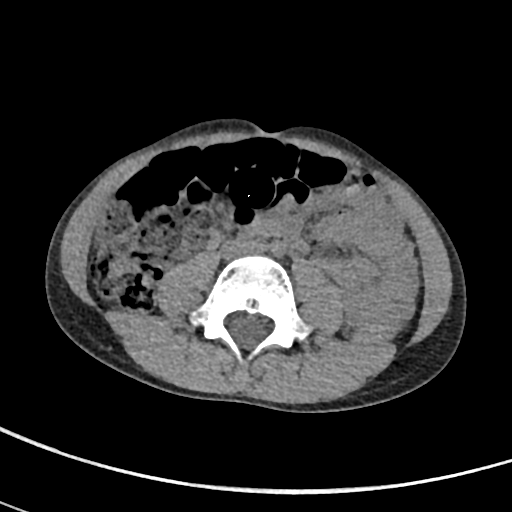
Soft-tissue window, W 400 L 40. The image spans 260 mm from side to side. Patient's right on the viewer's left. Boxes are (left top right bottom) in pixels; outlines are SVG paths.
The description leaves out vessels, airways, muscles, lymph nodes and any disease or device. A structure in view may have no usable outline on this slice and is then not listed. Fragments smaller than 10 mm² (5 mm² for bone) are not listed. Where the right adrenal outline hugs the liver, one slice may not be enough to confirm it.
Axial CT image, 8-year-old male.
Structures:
Large intestine: outline M94 246L119 254L130 250H144L165 264L167 272L159 282L157 305L154 309L138 314L113 309L101 303L88 278V257Z; (351 324 399 343); about 12.7 cm² on this slice
Small intestine: outline M250 136L282 138L367 170L400 206L405 231L417 258L420 280L415 313L406 325L370 322L345 333L344 304L339 290L321 269L300 256L243 253L224 257L219 249H207L170 266L145 248L134 247L121 252L94 243L96 222L110 196L155 153L185 145Z; about 92.5 cm² on this slice
Skeleton: outline M254 256L267 258L284 270L291 285L295 311L311 328L303 338L295 336L288 347L274 343L255 353L274 330V320L259 311H231L224 316L222 324L239 352L240 361L224 339L207 338L204 325L194 324L190 318L206 302L220 274L229 264L240 258Z
Outer skin contour: outline M217 118L242 119L270 134L297 126L318 127L339 134L402 177L431 208L453 243L465 282V321L461 337L449 361L433 378L399 397L365 407L330 412L282 411L245 403L186 397L152 387L97 360L62 330L47 298L46 259L56 225L68 205L96 175L122 156L184 127Z